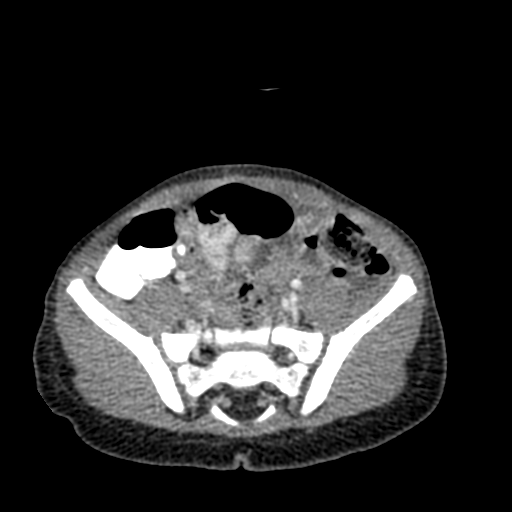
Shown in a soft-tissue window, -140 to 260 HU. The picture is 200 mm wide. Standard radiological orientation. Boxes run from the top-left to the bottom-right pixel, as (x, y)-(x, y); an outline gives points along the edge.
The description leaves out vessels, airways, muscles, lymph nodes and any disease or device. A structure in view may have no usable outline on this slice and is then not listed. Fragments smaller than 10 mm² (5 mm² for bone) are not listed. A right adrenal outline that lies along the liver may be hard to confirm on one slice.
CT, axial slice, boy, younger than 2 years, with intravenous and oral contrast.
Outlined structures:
- Small intestine: outline (236, 180) (330, 204) (333, 213) (318, 234) (318, 246) (327, 262) (322, 273) (296, 276) (279, 294) (273, 293) (268, 284) (247, 274) (234, 277) (222, 290) (229, 321) (217, 322) (190, 304) (194, 280) (179, 261) (198, 249) (195, 218) (190, 207) (192, 198) (207, 188); 20.4 cm²
- Large intestine: outline (165, 205) (183, 206) (189, 211) (195, 249) (178, 256) (173, 247) (170, 252) (176, 262) (164, 277) (149, 279) (139, 272) (137, 275) (143, 284) (130, 299) (108, 291) (98, 283) (96, 274) (114, 245) (118, 232) (135, 214); outline (240, 278) (249, 279) (264, 286) (269, 291) (271, 297) (271, 311) (268, 317) (261, 324) (252, 329) (239, 325) (233, 318) (228, 307) (227, 298) (229, 286) (234, 280); outline (339, 209) (355, 218) (388, 254) (396, 268) (393, 276) (387, 279) (373, 279) (352, 273) (342, 281) (328, 279) (327, 271) (333, 261) (322, 247) (321, 235) (325, 226) (330, 223); 16.8 cm²
- Bones: outline (77, 278) (80, 278) (88, 291) (112, 313) (142, 335) (151, 337) (171, 373) (183, 406) (181, 411) (175, 411) (162, 400) (138, 358) (89, 318) (67, 292) (70, 282); outline (163, 332) (172, 334) (193, 334) (200, 332) (200, 334) (195, 346) (189, 352) (186, 361) (174, 362) (168, 358) (162, 346) (161, 334); outline (281, 325) (304, 332) (320, 332) (323, 337) (319, 354) (312, 362) (305, 364) (307, 372) (295, 395) (290, 396) (274, 383) (263, 380) (247, 386) (218, 381) (193, 396) (180, 381) (178, 368) (183, 364) (206, 370) (221, 354) (233, 351) (258, 351) (265, 354) (278, 368) (289, 368) (299, 362) (297, 356) (290, 355) (293, 352) (289, 347) (273, 343) (271, 333) (265, 345) (247, 341) (221, 345) (215, 340) (217, 328) (245, 332) (266, 326) (271, 331); (211, 405)-(237, 425); outline (401, 274) (411, 278) (416, 288) (415, 293) (358, 340) (342, 362) (322, 402) (306, 414) (302, 413) (306, 394) (326, 353) (330, 338) (343, 331) (371, 309) (390, 290)
- Skin surface: outline (238, 164) (277, 166) (313, 176) (388, 219) (409, 236) (427, 267) (443, 329) (446, 377) (441, 397) (422, 421) (381, 445) (295, 469) (242, 471) (160, 466) (103, 453) (82, 440) (49, 405) (36, 381) (33, 349) (52, 278) (67, 253) (83, 236) (158, 183) (195, 168)